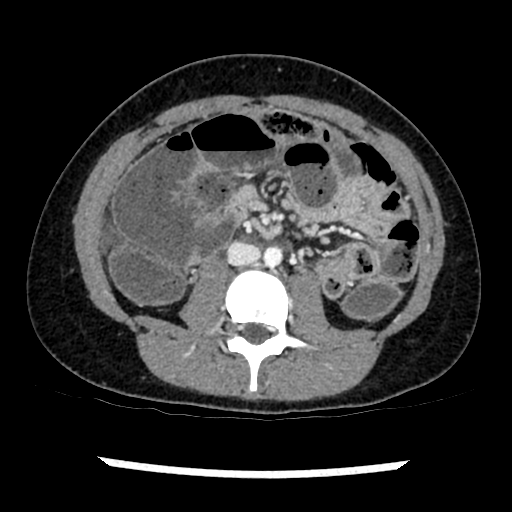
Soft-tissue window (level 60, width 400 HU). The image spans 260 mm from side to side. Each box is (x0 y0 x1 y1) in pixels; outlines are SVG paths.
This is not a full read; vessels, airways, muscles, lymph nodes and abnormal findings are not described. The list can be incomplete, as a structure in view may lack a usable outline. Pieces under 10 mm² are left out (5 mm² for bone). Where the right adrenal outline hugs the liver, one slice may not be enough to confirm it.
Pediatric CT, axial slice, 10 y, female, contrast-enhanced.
Structures:
| Structure | Location |
|---|---|
| Spinal canal | (243 324 268 344) |
| Small intestine | outline M226 113L249 117L277 142L323 140L336 143L361 139L372 144L392 166L397 188L409 207L410 216L419 225V254L414 277L406 282L383 276L346 279L345 291L330 299L314 266L316 261L334 257L335 251L348 243L358 242L373 247L374 242L370 236L341 221H296L284 203L291 182L276 169L265 172L237 170L233 173L238 179L252 181L258 195L249 206L251 213L241 221L228 245L201 263L179 266L128 239L117 227L111 211L112 194L121 177L170 137Z |
| Large intestine | outline M120 242L131 244L182 272L188 282L183 296L176 301L159 305L141 304L126 296L113 282L108 270L110 253L113 247Z; outline M244 107L295 112L336 129L345 139H340L338 141L323 138L279 140L268 134L251 116L237 111L238 108Z; (342 278 402 320) |
| Skeleton | outline M243 272L270 274L285 290L288 297L285 333L305 344L287 345L279 354L266 356L260 362L254 391L249 388L251 374L248 361L243 354L231 352L227 341L239 336L251 344L258 345L277 335L279 331L272 324L232 321L225 306L226 293L234 279Z |
| Outer skin contour | outline M239 53L304 58L354 78L408 118L450 170L473 226L480 265V303L475 327L465 349L452 366L433 381L393 399L364 407L276 415L215 411L135 399L96 387L60 364L38 338L27 305L29 254L44 205L72 156L107 115L149 82L197 60Z |